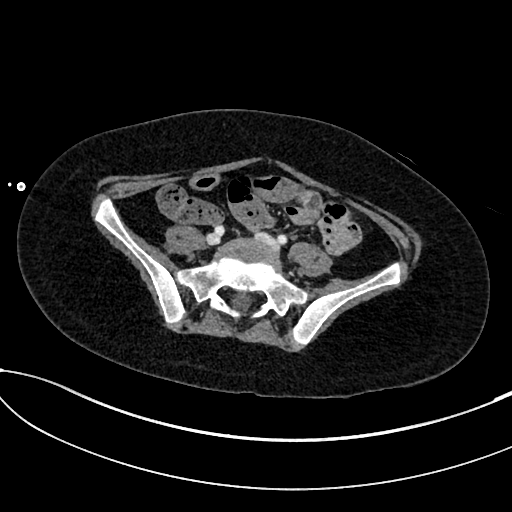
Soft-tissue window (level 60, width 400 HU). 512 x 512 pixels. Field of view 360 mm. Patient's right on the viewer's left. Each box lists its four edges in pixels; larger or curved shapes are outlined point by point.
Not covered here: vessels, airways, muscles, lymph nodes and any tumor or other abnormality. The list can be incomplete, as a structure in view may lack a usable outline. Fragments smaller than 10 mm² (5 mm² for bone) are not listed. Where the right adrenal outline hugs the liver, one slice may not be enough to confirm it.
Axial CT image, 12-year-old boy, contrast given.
On this slice:
- Large bowel: left=155, top=183, right=224, bottom=225; left=190, top=173, right=220, bottom=191; left=222, top=175, right=229, bottom=182
- Small bowel: outline (269, 175) (285, 176) (349, 206) (353, 220) (361, 230) (360, 241) (340, 255) (331, 255) (323, 247) (322, 234) (317, 226) (312, 223) (293, 223) (279, 203) (268, 200) (263, 203) (276, 221) (275, 227) (254, 233) (245, 229) (230, 211) (226, 197) (227, 185) (238, 176) (253, 179)
- Bone: outline (105, 200) (111, 203) (123, 229) (133, 242) (164, 267) (173, 279) (183, 307) (183, 313) (176, 321) (168, 321) (166, 319) (152, 277) (142, 261) (119, 237) (96, 219) (96, 214) (100, 205); outline (223, 258) (238, 260) (245, 264) (262, 263) (270, 266) (287, 282) (304, 292) (305, 300) (300, 303) (291, 302) (283, 314) (270, 308) (257, 316) (255, 314) (268, 300) (262, 290) (239, 289) (223, 285) (217, 289) (216, 293) (224, 304) (235, 312) (233, 315) (213, 307) (209, 298) (198, 300) (193, 290) (178, 279) (178, 273) (182, 270) (201, 268); outline (394, 264) (399, 267) (399, 280) (396, 283) (380, 285) (349, 298) (322, 322) (306, 343) (301, 343) (295, 339) (294, 328) (309, 305) (315, 300) (328, 294) (348, 290) (361, 284) (365, 284)
- Body surface (skin): outline (221, 108) (301, 116) (344, 128) (403, 161) (459, 209) (475, 232) (485, 256) (489, 301) (479, 337) (455, 366) (439, 377) (417, 385) (343, 399) (260, 397) (200, 389) (128, 369) (81, 347) (48, 320) (26, 286) (16, 247) (22, 208) (28, 191) (38, 178) (66, 150) (96, 134) (175, 114)